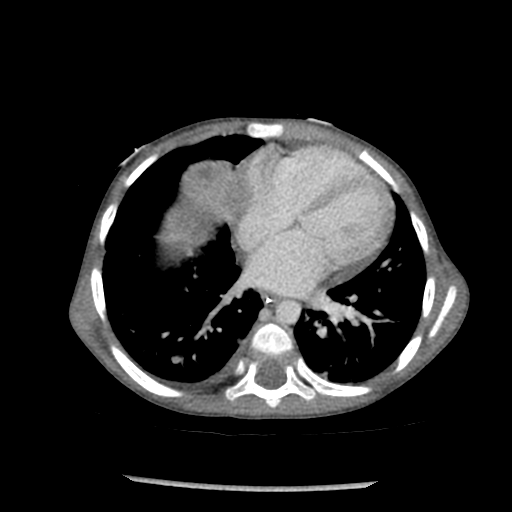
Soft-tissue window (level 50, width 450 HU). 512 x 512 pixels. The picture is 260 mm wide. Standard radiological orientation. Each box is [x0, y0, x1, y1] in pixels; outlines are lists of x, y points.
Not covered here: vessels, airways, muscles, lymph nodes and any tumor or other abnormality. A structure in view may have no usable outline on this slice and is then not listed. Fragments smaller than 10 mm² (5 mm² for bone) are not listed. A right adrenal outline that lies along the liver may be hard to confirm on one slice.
Pediatric CT, axial slice, 3 y, boy, IV and oral contrast given.
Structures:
The spinal canal is at [256, 359, 284, 388]. Right lung: outline 235,133 260,138 264,142 236,164 205,159 189,165 181,176 177,197 163,215 154,237 161,261 167,266 177,265 197,255 214,237 217,228 226,225 241,271 221,296 220,303 228,304 251,288 259,294 263,306 250,331 239,341 234,354 219,372 194,384 167,381 141,368 110,327 102,282 104,242 124,192 160,156 179,146; 59.2 cm². Left lung at outline 394,194 407,208 425,261 419,319 405,346 383,370 363,381 331,381 326,371 314,371 307,365 298,348 294,326 304,310 320,310 339,334 342,333 338,326 340,322 346,320 352,326 364,324 373,344 376,335 373,324 391,321 383,317 373,319 359,311 353,305 358,299 355,293 346,297 349,301 346,304 335,301 328,291 364,270 388,244 396,220 with a hole 315,320 328,328 325,338 315,333; 29.2 cm². The heart is at outline 277,141 310,142 353,156 384,183 393,203 391,231 373,261 343,282 305,299 274,293 249,279 242,267 237,244 236,222 247,196 248,164 259,149; 50.0 cm². The esophagus is at [262, 292, 277, 307]. Liver at outline 202,161 226,161 230,164 234,179 233,200 221,222 198,247 168,259 160,245 161,227 178,201 186,171 191,165; 12.2 cm². The bones are at [91, 270, 104, 316]; [99, 206, 115, 240]; outline 115,349 119,350 138,369 155,382 176,392 178,395 159,395 143,387 121,366 113,353; outline 152,156 155,157 154,160 131,183 126,184 125,181 132,172 144,161; outline 251,364 254,364 256,368 253,377 254,382 267,390 276,390 287,381 286,370 290,366 295,377 305,386 310,388 314,392 314,395 307,399 297,393 288,393 279,398 279,401 274,406 271,406 265,398 260,397 254,393 244,393 237,396 233,400 229,399 226,396 226,391 234,387 246,375; [237, 363, 243, 372]; [249, 124, 281, 136]; [253, 324, 291, 353]; outline 299,359 301,359 309,370 327,382 344,386 363,387 366,388 366,391 361,394 353,396 333,396 319,392 307,379 300,374 297,367 297,362; outline 364,151 389,174 395,185 387,181 371,166 360,158 360,154; [397, 337, 420, 370]; [412, 214, 427, 250]; [423, 279, 434, 316]; outline 451,287 453,287 455,290 453,302 443,317 435,333 433,335 430,335 430,332 440,315 444,302. Skin surface: outline 222,118 306,118 327,122 382,151 413,184 441,245 463,277 468,294 467,309 458,330 446,346 414,376 380,399 345,413 307,419 249,420 189,415 157,405 128,388 98,361 76,333 70,319 74,287 94,221 121,165 139,148 163,136 198,122.